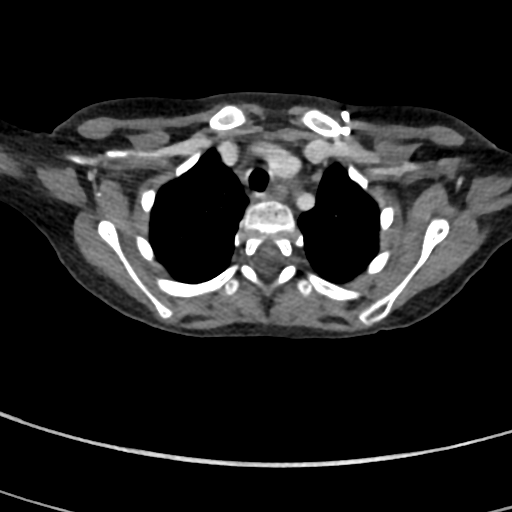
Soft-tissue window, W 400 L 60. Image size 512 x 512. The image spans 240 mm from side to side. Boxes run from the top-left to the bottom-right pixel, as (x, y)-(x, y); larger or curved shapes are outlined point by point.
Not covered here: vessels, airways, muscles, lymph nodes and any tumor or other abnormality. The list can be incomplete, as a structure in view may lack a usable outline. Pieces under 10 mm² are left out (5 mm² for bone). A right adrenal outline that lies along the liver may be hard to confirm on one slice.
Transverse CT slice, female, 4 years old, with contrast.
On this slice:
- Right lung: outline (212, 149) (220, 164) (237, 179) (246, 203) (233, 234) (233, 250) (228, 263) (209, 279) (190, 283) (176, 278) (155, 253) (150, 240) (150, 221) (161, 188) (191, 170); area 19.1 cm²
- Vertebral canal: (255, 241)-(281, 276)
- Esophagus: (270, 183)-(289, 200)
- Left lung: outline (335, 164) (372, 200) (379, 214) (375, 254) (361, 270) (344, 281) (331, 281) (315, 269) (306, 254) (304, 234) (299, 225) (300, 217) (316, 206) (322, 177); area 14.0 cm²
- Bone: outline (102, 221) (108, 221) (113, 225) (117, 235) (120, 250) (125, 260) (145, 289) (158, 302) (171, 312) (169, 316) (164, 317) (160, 314) (149, 296) (130, 275) (123, 261) (116, 251) (99, 234) (98, 226); (137, 237)-(152, 259); (141, 190)-(154, 211); outline (234, 266) (235, 269) (230, 279) (235, 281) (237, 285) (235, 290) (231, 293) (228, 293) (225, 289) (225, 285) (222, 284) (216, 289) (196, 295) (178, 296) (172, 295) (164, 291) (158, 283) (159, 280) (163, 279) (189, 285) (201, 284) (215, 278) (227, 269); (176, 153)-(199, 175); (210, 106)-(244, 130); (242, 265)-(256, 281); (244, 202)-(293, 233); (246, 238)-(261, 255); (276, 239)-(291, 255); (278, 266)-(294, 282); (297, 237)-(302, 245); outline (311, 275) (316, 276) (330, 284) (333, 284) (345, 290) (355, 292) (357, 295) (355, 297) (341, 300) (335, 299) (321, 293) (313, 285) (311, 286) (309, 292) (304, 293) (300, 290) (299, 284) (301, 282) (308, 282) (310, 280); (303, 110)-(339, 137); (348, 167)-(367, 187); outline (434, 220) (444, 220) (447, 223) (448, 232) (446, 235) (432, 248) (425, 261) (413, 273) (392, 302) (387, 313) (371, 324) (363, 321) (360, 318) (361, 314) (378, 301) (389, 295) (415, 267) (422, 253) (426, 231); (369, 252)-(388, 273); (381, 208)-(393, 229)
- Body surface (skin): outline (229, 92) (296, 93) (358, 104) (420, 106) (458, 118) (496, 144) (510, 149) (510, 243) (500, 248) (445, 305) (404, 327) (334, 339) (196, 337) (152, 327) (98, 299) (72, 277) (44, 236) (28, 220) (1, 204) (1, 119) (27, 128) (46, 129) (82, 108) (106, 100) (143, 96) (192, 98)